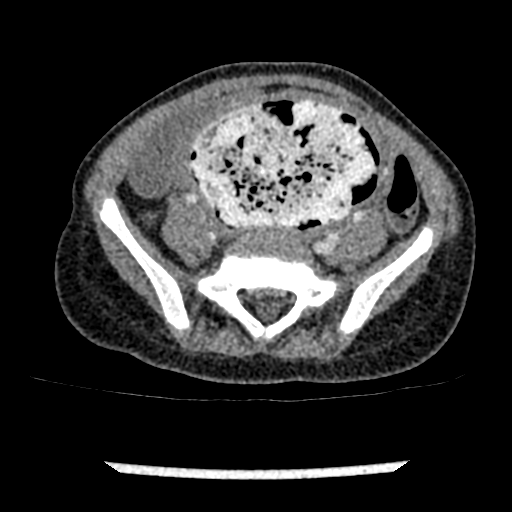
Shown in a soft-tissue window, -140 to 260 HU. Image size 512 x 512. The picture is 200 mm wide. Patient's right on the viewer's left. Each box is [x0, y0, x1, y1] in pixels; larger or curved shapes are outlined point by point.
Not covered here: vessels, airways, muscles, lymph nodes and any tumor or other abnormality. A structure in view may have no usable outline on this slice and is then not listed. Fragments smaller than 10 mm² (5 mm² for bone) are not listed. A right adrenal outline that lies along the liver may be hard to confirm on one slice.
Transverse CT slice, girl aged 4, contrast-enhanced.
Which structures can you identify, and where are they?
Small intestine: outline 393,146 399,148 411,163 419,190 417,217 407,231 399,234 391,232 385,226 381,213 388,154; 3.9 cm². Large intestine at [139, 208, 160, 228]. The urinary bladder is at outline 252,88 261,91 219,109 189,135 181,149 173,179 162,195 147,198 133,190 128,178 128,159 136,140 150,125 181,108; 7.3 cm². Rectum: outline 271,93 318,95 348,104 373,123 381,140 381,174 372,196 340,221 312,237 299,236 282,228 225,231 195,195 184,173 185,146 203,123 233,104; 34.7 cm². Bones: outline 106,198 111,198 115,202 126,227 140,247 177,284 189,322 186,328 178,329 167,320 160,299 145,270 118,236 101,219 100,212; outline 232,255 239,258 263,256 275,257 284,262 302,262 319,279 332,281 336,285 335,290 322,304 306,306 294,322 270,338 263,335 255,337 241,321 198,289 198,282 212,276 223,260 with a hole 268,286 290,290 297,298 285,316 264,328 242,307 236,291 241,287 252,289; outline 426,227 432,231 431,244 427,250 411,262 384,288 368,316 359,327 348,333 340,329 342,319 359,285 395,261. Skin surface: outline 247,61 317,62 351,72 390,100 448,156 460,172 471,197 475,220 471,283 453,332 421,364 396,375 355,383 219,384 162,369 97,345 84,337 64,313 55,285 55,258 69,214 76,174 87,153 118,121 162,90 204,70.